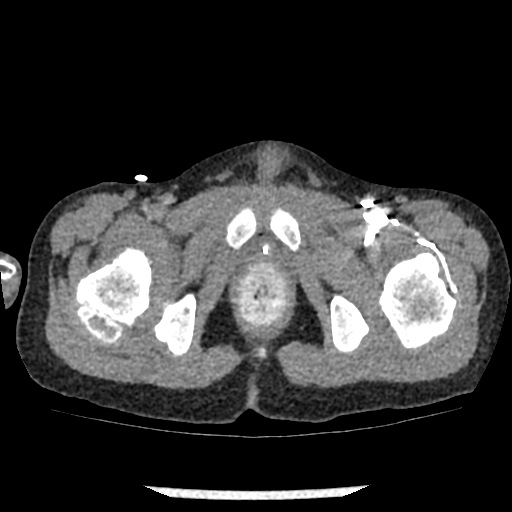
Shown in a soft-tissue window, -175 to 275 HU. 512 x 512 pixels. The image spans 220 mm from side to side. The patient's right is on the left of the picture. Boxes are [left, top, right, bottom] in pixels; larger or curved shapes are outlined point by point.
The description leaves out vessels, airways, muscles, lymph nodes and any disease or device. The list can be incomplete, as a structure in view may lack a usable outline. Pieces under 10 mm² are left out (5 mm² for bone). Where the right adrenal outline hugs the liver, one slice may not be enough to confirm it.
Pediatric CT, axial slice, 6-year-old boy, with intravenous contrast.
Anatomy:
The rectum is at outline 257,262 268,262 277,266 282,271 287,283 287,303 282,316 275,323 264,328 254,328 247,325 242,320 237,307 240,278 249,266; 5.2 cm². Prostate at [252, 237, 277, 259]. The right proximal femur is at outline 128,248 141,251 149,264 151,273 148,305 134,317 130,326 120,321 122,332 115,341 109,343 94,335 80,319 78,310 81,304 77,299 77,289 82,279 110,264; 8.8 cm². The left proximal femur is at outline 423,253 428,253 437,260 438,277 447,293 456,301 446,331 433,335 421,345 406,347 385,315 380,298 390,271 396,265; 9.0 cm². The other bones are at [154, 294, 196, 355]; [226, 208, 256, 248]; [270, 209, 300, 250]; [330, 296, 368, 351]. Skin surface: outline 263,140 294,144 349,174 371,182 454,194 473,203 487,215 510,251 507,299 510,307 478,379 460,395 413,409 375,410 320,423 284,421 251,414 218,425 191,425 138,417 63,395 39,383 20,352 14,311 1,298 1,254 17,256 23,253 46,215 62,199 79,190 109,182 128,185 164,182 219,152.